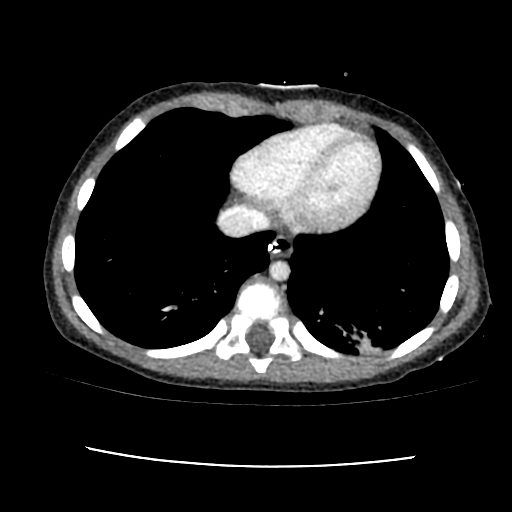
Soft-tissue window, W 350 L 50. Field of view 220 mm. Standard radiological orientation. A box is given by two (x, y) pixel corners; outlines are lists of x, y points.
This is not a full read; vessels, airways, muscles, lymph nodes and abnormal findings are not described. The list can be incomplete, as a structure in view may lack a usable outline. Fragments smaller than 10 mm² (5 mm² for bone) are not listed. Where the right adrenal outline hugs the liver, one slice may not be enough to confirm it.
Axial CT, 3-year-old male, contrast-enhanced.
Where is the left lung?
Outline (377, 129) (386, 132) (413, 159) (431, 187) (443, 219) (449, 268) (437, 310) (425, 326) (390, 346) (387, 338) (383, 344) (376, 344) (364, 329) (350, 321) (347, 329) (341, 323) (335, 323) (350, 345) (350, 350) (344, 352) (319, 341) (292, 309) (288, 300) (288, 281) (292, 273) (290, 259) (298, 236) (325, 236) (347, 230) (370, 211) (380, 189) (384, 169) (376, 138).
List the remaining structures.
Spinal canal: (248, 328)-(270, 352)
Right lung: outline (178, 108) (218, 112) (228, 118) (269, 116) (289, 124) (287, 129) (264, 137) (235, 157) (227, 172) (227, 193) (214, 216) (208, 218) (217, 231) (228, 238) (245, 238) (260, 232) (270, 232) (273, 238) (267, 243) (267, 266) (248, 275) (240, 283) (233, 304) (207, 333) (171, 347) (143, 347) (107, 329) (84, 300) (74, 274) (76, 229) (96, 181) (112, 157) (155, 118) with a hole (169, 303) (180, 305) (167, 313) (159, 310)
Heart: outline (322, 122) (352, 124) (368, 132) (376, 142) (381, 160) (379, 179) (366, 211) (346, 227) (326, 233) (299, 232) (290, 236) (235, 195) (230, 185) (230, 171) (238, 157) (267, 138)
Esophagus: (268, 235)-(292, 258)
Skeleton: (61, 236)-(74, 270); (73, 296)-(101, 332); (77, 179)-(94, 209); (116, 118)-(144, 148); outline (221, 320) (223, 320) (226, 325) (225, 333) (210, 348) (206, 348) (191, 354) (173, 358) (153, 357) (147, 353) (151, 350) (174, 348) (199, 340) (211, 332); outline (256, 284) (270, 288) (273, 291) (273, 296) (278, 299) (275, 313) (271, 318) (285, 318) (287, 320) (288, 333) (296, 344) (300, 356) (298, 359) (293, 360) (292, 356) (286, 353) (272, 353) (270, 351) (275, 340) (274, 329) (270, 325) (269, 319) (261, 317) (255, 318) (246, 328) (244, 339) (249, 348) (246, 353) (236, 352) (227, 359) (221, 358) (216, 353) (218, 344) (231, 331) (232, 319) (241, 313) (238, 301) (242, 292) (249, 286); (250, 358)-(271, 372); outline (298, 322) (300, 322) (318, 342) (335, 352) (337, 356) (326, 357) (307, 350) (296, 337) (293, 331) (294, 326); (392, 328)-(432, 357); outline (410, 146) (413, 146) (421, 153) (432, 169) (439, 186) (439, 189) (437, 191) (429, 182) (410, 152); (441, 276)-(458, 311); (446, 222)-(460, 260)
Outer skin contour: outline (194, 82) (307, 84) (336, 88) (373, 98) (418, 123) (453, 172) (479, 231) (489, 302) (481, 323) (471, 336) (438, 361) (395, 381) (322, 394) (227, 392) (169, 385) (98, 357) (67, 339) (50, 314) (43, 276) (48, 233) (62, 189) (88, 146) (118, 113) (146, 94)